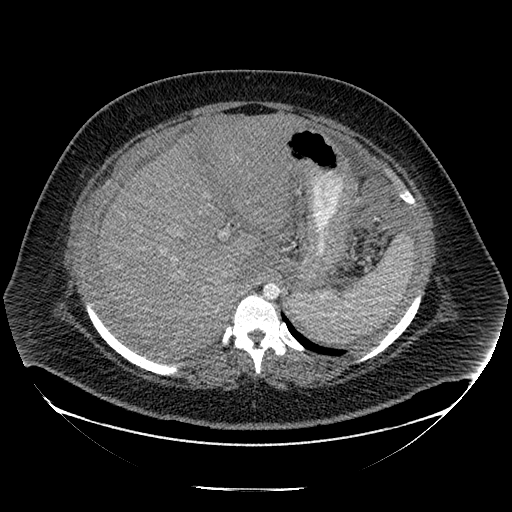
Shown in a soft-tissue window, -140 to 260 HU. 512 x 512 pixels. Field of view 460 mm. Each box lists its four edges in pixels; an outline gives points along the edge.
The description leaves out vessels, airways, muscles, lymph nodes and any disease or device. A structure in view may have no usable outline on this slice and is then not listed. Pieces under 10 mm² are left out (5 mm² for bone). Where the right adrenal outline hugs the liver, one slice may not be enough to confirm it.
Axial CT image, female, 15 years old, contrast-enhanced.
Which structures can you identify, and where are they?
The liver is at outline (273, 114) (304, 117) (286, 136) (293, 192) (292, 229) (280, 251) (281, 275) (248, 290) (228, 310) (219, 336) (206, 347) (178, 360) (158, 360) (144, 355) (127, 338) (115, 315) (99, 263) (97, 235) (107, 208) (133, 174) (166, 151) (190, 126) (217, 115). Spinal canal at outline (255, 328) (261, 328) (265, 333) (264, 337) (259, 341) (253, 341) (248, 337) (248, 332). The spleen is at outline (401, 232) (411, 235) (414, 242) (411, 276) (396, 308) (379, 327) (357, 339) (336, 342) (311, 335) (293, 320) (285, 305) (288, 296) (350, 288) (382, 262) (392, 240). The stomach is at outline (297, 126) (311, 126) (329, 136) (348, 161) (357, 184) (341, 261) (322, 286) (305, 289) (289, 289) (286, 284) (288, 274) (302, 253) (307, 211) (303, 179) (288, 150) (289, 133). Left lung at outline (291, 327) (313, 344) (327, 349) (331, 352) (320, 352) (306, 347) (292, 333). Bones at outline (89, 306) (108, 331) (125, 347) (149, 361) (169, 367) (174, 367) (176, 370) (172, 373) (161, 374) (141, 367) (127, 359) (113, 348) (99, 333) (89, 315) (87, 308); outline (254, 295) (261, 297) (272, 305) (278, 321) (281, 324) (285, 324) (289, 333) (303, 348) (297, 350) (285, 343) (283, 345) (284, 353) (277, 354) (269, 346) (263, 353) (259, 372) (256, 371) (251, 355) (245, 349) (235, 345) (236, 336) (233, 333) (226, 342) (223, 341) (226, 329) (228, 327) (232, 328) (235, 324) (234, 315) (239, 304) (245, 298) with a hole (256, 328) (260, 328) (265, 332) (265, 336) (260, 344) (262, 346) (261, 349) (253, 349) (253, 343) (247, 335) (249, 331); outline (418, 297) (420, 299) (418, 308) (413, 318) (405, 329) (383, 350) (371, 357) (361, 360) (364, 356) (371, 352) (380, 344) (381, 341) (404, 316) (414, 300); left=401, top=191, right=414, bottom=203. Skin surface: outline (238, 69) (308, 72) (348, 82) (390, 105) (423, 138) (461, 196) (508, 294) (492, 355) (471, 384) (447, 383) (385, 409) (329, 425) (278, 431) (233, 431) (191, 427) (127, 411) (23, 361) (3, 295) (36, 203) (74, 135) (103, 106) (139, 86) (190, 72).